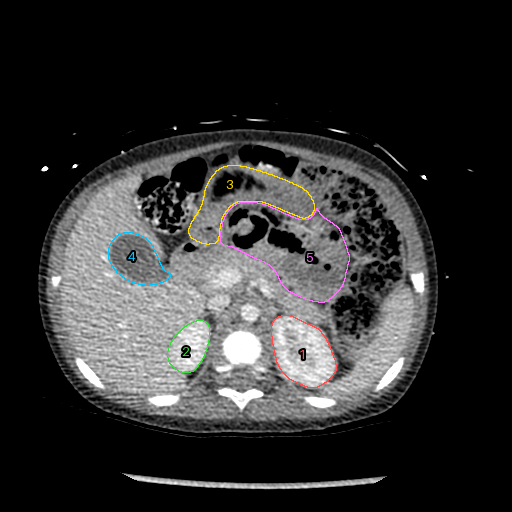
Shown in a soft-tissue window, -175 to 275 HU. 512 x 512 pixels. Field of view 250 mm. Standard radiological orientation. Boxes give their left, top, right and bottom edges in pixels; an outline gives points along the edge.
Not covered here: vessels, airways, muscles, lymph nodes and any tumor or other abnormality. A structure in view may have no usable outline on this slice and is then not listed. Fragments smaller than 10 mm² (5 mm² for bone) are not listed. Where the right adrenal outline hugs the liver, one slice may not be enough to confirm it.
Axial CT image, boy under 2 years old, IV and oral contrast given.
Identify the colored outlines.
1: left kidney
2: right kidney
3: stomach
4: gallbladder
5: small intestine
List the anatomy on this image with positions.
- Liver: outline (133, 175) (139, 175) (140, 179) (130, 191) (131, 211) (136, 222) (155, 238) (163, 255) (160, 256) (145, 234) (123, 230) (114, 234) (105, 246) (108, 264) (120, 279) (132, 285) (159, 286) (176, 276) (206, 298) (199, 314) (175, 331) (165, 349) (168, 365) (186, 377) (186, 386) (172, 394) (129, 392) (107, 383) (73, 346) (62, 317) (61, 274) (72, 228) (84, 207) (100, 190)
- Gallbladder: outline (123, 232) (132, 232) (145, 237) (153, 246) (162, 267) (171, 274) (169, 278) (157, 284) (144, 285) (129, 281) (117, 273) (108, 259) (108, 247) (111, 241)
- Large intestine: outline (244, 143) (274, 146) (306, 160) (333, 164) (364, 176) (382, 193) (397, 220) (406, 252) (405, 278) (384, 304) (376, 333) (351, 367) (343, 362) (332, 343) (326, 313) (326, 304) (345, 284) (351, 255) (341, 228) (320, 211) (306, 187) (264, 169) (226, 163) (216, 167) (205, 181) (199, 205) (182, 232) (171, 235) (158, 233) (142, 224) (134, 214) (132, 190) (149, 175) (178, 160) (232, 151)
- Right kidney: outline (196, 320) (203, 320) (209, 326) (209, 340) (207, 348) (202, 360) (193, 371) (181, 372) (169, 363) (167, 357) (168, 347) (173, 337) (184, 326)
- Duodenum: outline (184, 242) (195, 242) (198, 244) (210, 246) (207, 252) (196, 264) (194, 269) (194, 279) (192, 281) (176, 272) (169, 261) (169, 256) (171, 252) (178, 245)
- Stomach: outline (227, 165) (260, 170) (302, 187) (313, 200) (312, 214) (302, 218) (261, 201) (238, 201) (223, 215) (215, 243) (196, 241) (188, 233) (190, 223) (200, 208) (209, 179) (216, 170)
- Pancreas: outline (216, 247) (231, 248) (266, 265) (275, 275) (279, 285) (288, 294) (319, 307) (326, 316) (326, 322) (315, 324) (290, 311) (279, 302) (272, 288) (263, 277) (258, 276) (248, 280) (240, 269) (235, 266) (225, 265) (216, 271) (215, 278) (222, 288) (221, 291) (213, 294) (200, 291) (196, 284) (196, 269)
- Right adrenal gland: left=200, top=311, right=219, bottom=319
- Small intestine: outline (239, 202) (262, 203) (299, 219) (309, 218) (317, 208) (339, 228) (349, 254) (340, 289) (324, 302) (305, 299) (288, 291) (268, 264) (223, 245) (220, 242) (222, 221) (227, 211)
- Spinal canal: outline (236, 366) (248, 366) (255, 371) (256, 381) (252, 388) (246, 391) (236, 391) (228, 385) (228, 374) (230, 370)
- Left kidney: outline (281, 315) (293, 316) (318, 328) (326, 338) (335, 359) (336, 370) (323, 384) (317, 387) (304, 386) (289, 379) (279, 368) (272, 344) (271, 325) (273, 320)
- Spleen: outline (408, 287) (413, 297) (413, 315) (407, 339) (396, 358) (372, 384) (355, 395) (335, 397) (323, 394) (321, 392) (326, 384) (342, 378) (354, 368) (365, 349) (379, 332) (389, 300) (399, 290)
- Skeleton: left=52, top=277, right=59, bottom=285; left=76, top=358, right=103, bottom=387; left=148, top=395, right=178, bottom=405; outline (239, 330) (250, 332) (258, 339) (261, 348) (259, 356) (252, 364) (233, 364) (231, 368) (228, 370) (218, 371) (216, 369) (218, 366) (225, 366) (230, 363) (230, 361) (223, 353) (222, 344) (224, 340) (231, 333); outline (223, 388) (233, 389) (240, 393) (243, 393) (249, 389) (255, 389) (259, 390) (263, 394) (257, 398) (250, 399) (242, 408) (240, 408) (231, 398) (221, 395) (219, 393) (218, 390); left=305, top=396, right=335, bottom=407; left=376, top=358, right=403, bottom=390; left=411, top=272, right=423, bottom=292
- Outer skin contour: outline (215, 128) (299, 130) (341, 138) (384, 159) (413, 193) (427, 223) (437, 264) (435, 321) (429, 345) (414, 379) (398, 401) (382, 413) (335, 427) (295, 433) (219, 435) (170, 431) (137, 423) (94, 406) (78, 393) (60, 368) (46, 337) (38, 298) (42, 245) (59, 205) (88, 171) (123, 150) (173, 134)